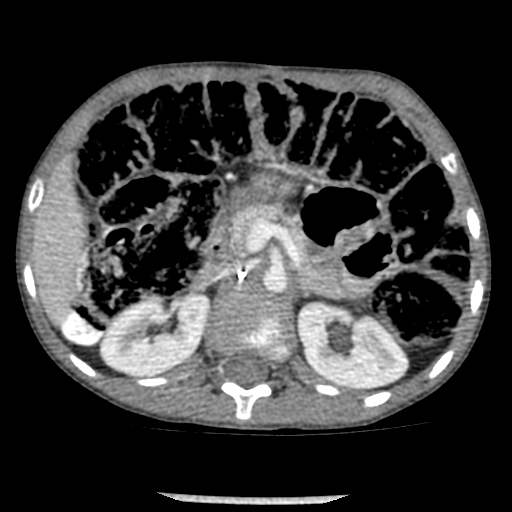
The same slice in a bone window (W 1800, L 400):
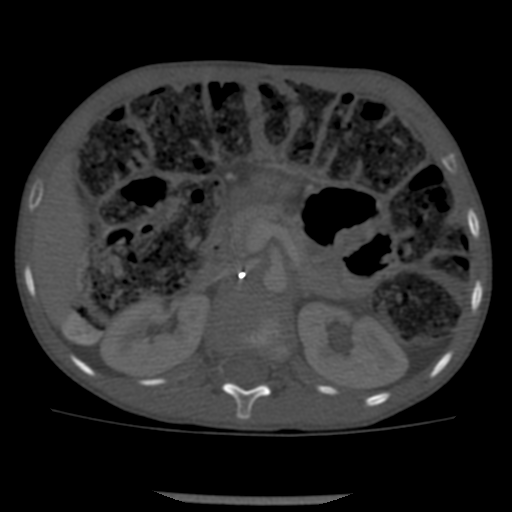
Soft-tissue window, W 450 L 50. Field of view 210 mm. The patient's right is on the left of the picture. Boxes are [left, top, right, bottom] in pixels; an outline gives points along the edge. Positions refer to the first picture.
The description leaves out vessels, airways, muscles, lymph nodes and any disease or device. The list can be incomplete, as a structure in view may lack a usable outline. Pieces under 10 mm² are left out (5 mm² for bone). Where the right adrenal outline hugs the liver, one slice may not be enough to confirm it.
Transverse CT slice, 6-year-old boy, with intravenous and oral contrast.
Outlined structures:
[{"structure": "liver", "location": ["outline 70,152 75,153 72,177 85,221 85,234 74,270 74,294 61,322 55,327 38,289 33,242 48,180 58,161"], "area": "about 10.0 cm² on this slice"},
{"structure": "large intestine", "location": ["outline 260,76 292,78 371,92 389,102 422,138 455,193 472,251 469,289 454,331 436,345 410,347 372,312 370,287 392,271 397,261 386,208 379,197 277,161 251,159 236,163 224,172 225,198 206,237 202,261 183,292 171,298 153,293 138,298 111,319 93,345 81,346 66,340 61,329 76,296 89,241 88,213 76,178 78,147 89,124 118,99 148,86 194,79"], "area": "about 101.8 cm² on this slice"},
{"structure": "right kidney", "location": ["outline 190,294 206,295 209,309 197,347 189,357 162,373 148,376 127,375 105,362 100,353 102,339 112,322 124,311 142,300 159,297 164,304 163,314 170,316 181,298"], "area": "about 10.8 cm² on this slice"},
{"structure": "duodenum", "location": ["outline 217,225 221,226 227,235 229,249 227,261 213,277 203,283 195,285 194,282 196,278 207,263 210,239", "[230, 186, 252, 209]"], "area": "about 2.4 cm² on this slice"},
{"structure": "spinal canal", "location": ["[226, 352, 268, 385]"]},
{"structure": "pancreas", "location": ["outline 259,203 273,203 287,212 307,244 310,257 314,261 327,264 332,268 341,284 351,293 349,299 321,297 310,293 303,287 299,278 300,262 296,244 287,229 274,219 263,216 253,217 247,223 243,233 243,240 249,250 249,255 242,258 232,256 230,252 230,225 233,217 243,208"], "area": "about 5.4 cm² on this slice"},
{"structure": "stomach", "location": ["[250, 171, 298, 198]"], "area": "about 1.8 cm² on this slice"},
{"structure": "small intestine", "location": ["outline 275,162 378,200 391,238 393,257 389,266 367,284 363,294 354,294 329,263 313,256 297,222 297,211 306,189 295,178 264,168"], "area": "about 13.2 cm² on this slice"},
{"structure": "left kidney", "location": ["outline 315,302 337,305 355,317 368,316 378,321 407,355 405,373 391,383 365,389 344,387 320,377 306,361 298,330 300,311"], "area": "about 11.7 cm² on this slice"},
{"structure": "skeleton", "location": ["[24, 265, 35, 296]", "[28, 180, 43, 210]", "[70, 355, 95, 376]", "[138, 378, 166, 386]", "outline 226,382 232,382 245,390 251,389 260,384 266,384 270,389 270,393 267,396 260,396 257,398 251,406 250,416 246,419 241,419 236,416 237,404 234,398 226,393 221,387", "[246, 319, 278, 346]", "[276, 347, 285, 353]", "[316, 385, 338, 395]", "[365, 392, 390, 406]", "[429, 351, 453, 377]", "[442, 153, 455, 172]", "[466, 208, 479, 238]", "[470, 280, 483, 313]"]},
{"structure": "outer skin contour", "location": ["outline 195,61 380,72 411,88 444,125 461,154 481,203 488,235 491,283 485,316 469,353 456,371 429,395 381,421 322,433 251,433 175,424 140,416 106,401 63,371 43,348 24,311 15,265 20,205 36,162 68,117 112,80 147,66"]}]